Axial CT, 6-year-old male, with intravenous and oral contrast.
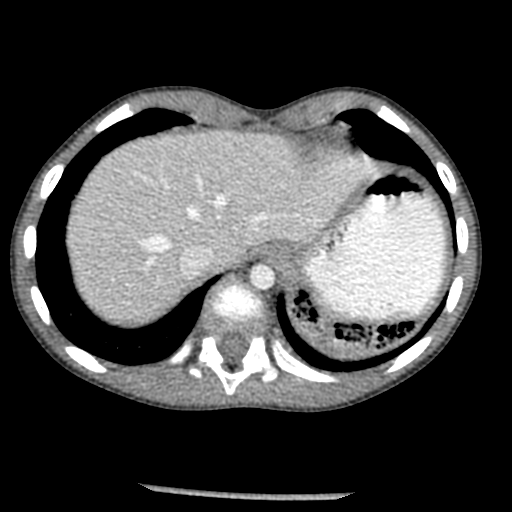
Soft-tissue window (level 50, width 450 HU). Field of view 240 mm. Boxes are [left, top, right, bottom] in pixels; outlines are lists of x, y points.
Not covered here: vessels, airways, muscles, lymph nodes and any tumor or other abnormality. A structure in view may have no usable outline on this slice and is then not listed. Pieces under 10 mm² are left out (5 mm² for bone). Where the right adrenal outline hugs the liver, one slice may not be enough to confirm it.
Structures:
- Spinal canal: outline 231,330 236,330 240,332 244,336 248,345 247,352 242,361 234,364 224,361 220,357 216,346 217,339 224,333
- Right lung: outline 150,108 171,110 190,121 128,139 102,155 86,174 69,203 64,226 65,252 73,287 85,307 100,321 131,330 155,323 190,293 210,283 193,326 170,354 157,361 125,364 105,359 76,345 56,325 38,285 37,228 49,196 73,158 106,129; about 26.7 cm² on this slice
- Left lung: outline 279,296 283,298 287,318 298,336 320,354 340,362 352,362 373,358 391,352 407,344 422,331 434,313 437,313 429,326 415,340 388,359 360,369 348,371 329,370 310,364 299,355 290,344 278,319 277,307; outline 352,109 364,109 372,112 404,133 422,150 447,192 452,213 451,218 439,194 422,174 411,166 376,158 358,144 351,126 339,117 342,112; about 11.1 cm² on this slice
- Heart: outline 318,131 336,131 344,134 358,148 360,153 353,156 319,156 309,158 302,157 296,149 295,141 302,136; about 3.1 cm² on this slice
- Esophagus: outline 269,243 280,243 284,245 285,252 279,258 273,261 259,261 252,258 252,253 257,247; about 1.1 cm² on this slice
- Liver: outline 188,130 274,133 285,138 303,162 357,159 376,164 379,168 364,178 341,203 334,216 318,229 296,236 286,244 267,241 256,245 239,262 211,271 143,323 130,325 106,319 88,304 74,277 67,246 67,226 74,202 99,162 116,149 149,136; about 80.0 cm² on this slice
- Stomach: outline 389,167 404,167 420,175 443,208 450,233 450,256 441,291 421,316 386,321 328,317 319,309 311,288 288,265 288,246 292,241 324,228 360,184; about 39.4 cm² on this slice
- Large intestine: outline 298,280 309,290 320,314 335,322 385,324 423,318 425,321 408,339 379,353 345,358 328,355 304,339 290,321 288,296; about 9.9 cm² on this slice
- Skeleton: [23, 226, 35, 258]; [30, 286, 49, 323]; [40, 164, 63, 198]; outline 69,346 78,348 89,354 105,369 105,371 95,372 78,363 65,350 66,347; [95, 104, 132, 131]; [171, 344, 189, 362]; [190, 368, 201, 377]; outline 207,337 212,337 215,340 216,349 222,357 220,366 224,371 230,374 239,372 244,368 242,360 249,349 252,339 254,337 261,337 264,342 264,350 269,360 269,364 276,371 276,376 272,380 264,381 262,377 266,372 263,368 260,371 253,372 247,376 235,387 231,394 226,393 218,375 206,365 205,362 202,362 199,359 202,350 202,342 204,338; outline 234,285 240,286 243,289 248,290 250,293 253,294 253,298 259,300 259,315 256,314 249,317 243,315 242,317 244,319 242,320 234,319 226,315 221,315 216,312 213,304 219,297 218,293; outline 276,341 278,341 282,348 292,357 304,365 317,372 328,375 336,380 327,382 311,381 305,378 299,378 296,375 282,369 278,365 274,355 273,346; [377, 106, 409, 132]; outline 428,336 431,337 429,343 417,357 394,371 388,371 395,360 402,353 420,340; [436, 162, 456, 193]; [446, 276, 462, 312]; [456, 217, 468, 253]
- Outer skin contour: outline 161,86 202,88 262,108 285,104 329,88 360,88 388,98 420,122 461,176 476,212 481,240 481,267 475,293 457,328 438,354 414,374 377,395 346,407 315,412 249,407 199,411 165,409 134,401 90,383 55,360 28,328 12,290 10,247 21,205 45,163 89,119 127,94